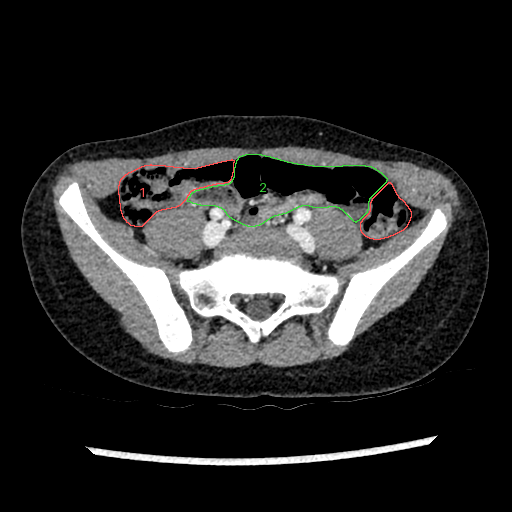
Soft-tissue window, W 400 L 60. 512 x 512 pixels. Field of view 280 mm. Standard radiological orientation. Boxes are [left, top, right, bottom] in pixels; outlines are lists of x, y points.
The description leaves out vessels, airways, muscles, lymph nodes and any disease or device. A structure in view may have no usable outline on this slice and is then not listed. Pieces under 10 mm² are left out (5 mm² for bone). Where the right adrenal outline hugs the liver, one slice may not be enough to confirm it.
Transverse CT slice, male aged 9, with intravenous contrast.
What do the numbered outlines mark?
1: large intestine
2: small intestine
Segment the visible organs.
[{"structure": "large intestine", "location": ["outline 231,159 234,160 233,172 228,182 192,190 180,205 157,211 142,226 130,225 123,218 118,185 120,179 128,172 150,164 196,168", "[360, 182, 411, 239]"], "area": "about 18.5 cm² on this slice"},
{"structure": "small intestine", "location": ["outline 245,154 261,154 314,166 371,166 387,180 369,199 367,212 356,222 335,206 302,205 259,225 247,226 229,217 220,207 187,201 195,190 229,183 234,176 236,160"], "area": "about 25.8 cm² on this slice"},
{"structure": "skeleton", "location": ["outline 74,182 78,185 87,214 101,238 126,259 164,272 171,292 191,330 192,339 183,351 173,352 165,346 159,336 156,321 135,285 60,205 60,197", "outline 236,254 258,260 274,258 287,261 310,274 334,277 338,282 337,292 319,312 291,315 266,335 260,328 259,337 253,342 234,321 222,315 205,316 196,311 179,282 181,272 198,270 224,256 with a hole 236,292 279,292 285,295 285,301 266,320 253,321 230,303 229,297", "outline 436,209 439,209 445,216 445,228 379,289 364,310 351,338 343,345 334,343 329,338 328,331 352,277 382,265 406,250 421,235"]},
{"structure": "outer skin contour", "location": ["outline 218,115 290,115 329,122 429,154 461,177 483,218 488,246 487,278 479,308 467,334 441,367 408,387 383,395 202,397 152,389 122,379 88,360 61,335 36,296 22,248 22,215 38,178 56,158 75,146 134,136 183,121"]}]